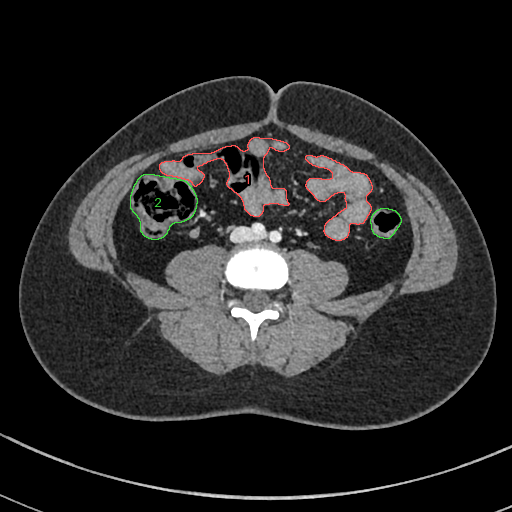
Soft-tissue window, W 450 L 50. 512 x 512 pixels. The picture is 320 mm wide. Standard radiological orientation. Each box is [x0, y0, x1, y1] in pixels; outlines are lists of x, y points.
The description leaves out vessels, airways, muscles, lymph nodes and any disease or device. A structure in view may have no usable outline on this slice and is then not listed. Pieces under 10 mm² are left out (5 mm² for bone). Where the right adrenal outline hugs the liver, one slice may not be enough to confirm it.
Axial CT, 10-year-old girl, contrast given.
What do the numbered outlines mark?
1: small intestine
2: large intestine
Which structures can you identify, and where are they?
- Large intestine: outline 143,174 184,180 191,186 197,198 193,215 184,221 173,223 167,233 158,239 151,239 142,234 139,219 130,208 130,195 133,186; [370, 208, 401, 238]
- Small intestine: outline 253,137 272,138 289,145 284,151 270,147 263,158 263,167 271,186 284,188 289,204 265,204 259,216 250,215 244,209 241,198 227,186 229,172 220,158 197,167 204,177 196,186 187,179 166,175 159,169 161,162 179,161 187,154 210,153 231,145 244,151; outline 306,155 316,157 323,155 331,158 353,172 366,174 371,182 372,189 366,196 371,210 363,223 351,223 349,225 348,235 344,239 332,239 325,235 323,230 325,223 346,207 345,195 343,192 338,192 325,201 319,201 314,197 306,188 306,181 309,178 329,179 332,177 332,173 326,168 309,163 305,159
- Bones: [225, 247, 288, 289]; outline 234,307 244,308 255,314 265,309 271,309 276,310 279,315 276,319 266,318 258,326 256,336 254,339 252,339 249,324 242,317 235,317 231,314 231,310
- Skin surface: outline 230,76 256,78 274,87 294,82 315,82 363,98 409,130 441,164 465,198 481,230 493,267 496,296 493,335 483,360 473,374 429,413 406,423 363,430 322,427 255,414 181,421 137,420 102,411 77,399 52,379 34,355 20,318 20,275 32,236 56,193 100,146 141,112 180,90